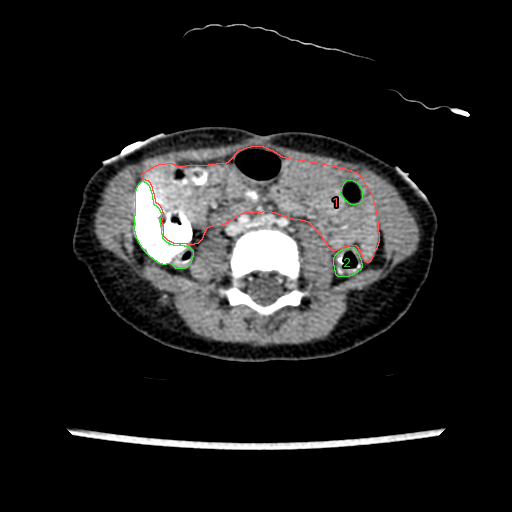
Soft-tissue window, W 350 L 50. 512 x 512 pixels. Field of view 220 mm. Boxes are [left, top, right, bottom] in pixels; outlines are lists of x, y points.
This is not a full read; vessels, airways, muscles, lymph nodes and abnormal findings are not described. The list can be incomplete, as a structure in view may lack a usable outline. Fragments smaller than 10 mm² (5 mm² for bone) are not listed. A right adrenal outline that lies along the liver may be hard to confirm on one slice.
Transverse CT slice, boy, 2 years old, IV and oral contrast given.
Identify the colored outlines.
1: small intestine
2: large intestine
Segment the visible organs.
[{"structure": "large intestine", "location": ["outline 141,181 149,185 153,203 161,212 162,237 171,244 188,246 193,250 191,262 187,267 175,268 170,263 159,263 150,257 139,244 134,231 134,215 135,190", "[333, 247, 362, 276]", "[340, 180, 362, 204]"]},
{"structure": "small intestine", "location": ["outline 250,146 263,146 283,157 345,168 359,174 373,197 378,222 379,242 371,260 364,261 355,245 331,250 307,221 270,211 245,212 222,225 210,226 198,243 167,240 163,236 162,210 155,202 150,183 141,175 158,164 225,163 238,150"]},
{"structure": "bones", "location": ["outline 234,287 242,293 248,295 253,302 262,307 266,307 275,303 282,296 295,290 300,292 302,295 297,305 284,305 268,314 265,314 245,304 232,305 229,301 226,292", "outline 264,229 281,232 295,243 299,268 294,278 276,269 254,269 238,277 233,275 231,259 237,241 248,232"]},
{"structure": "skin surface", "location": ["outline 210,126 234,127 259,135 305,132 335,138 395,166 418,186 435,216 433,254 419,292 394,324 365,343 328,357 240,362 215,359 164,345 139,332 113,311 74,248 76,219 88,181 109,158 138,141 159,134"]}]